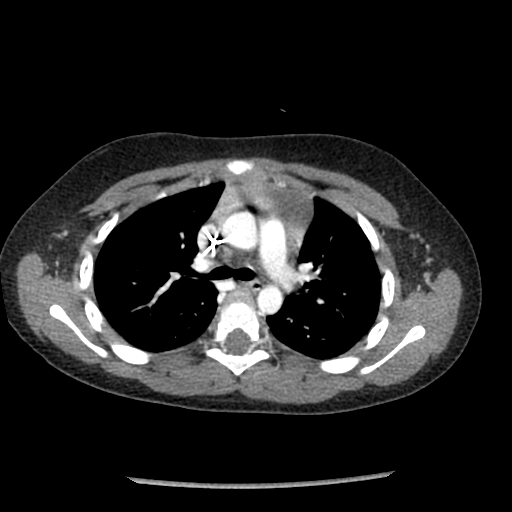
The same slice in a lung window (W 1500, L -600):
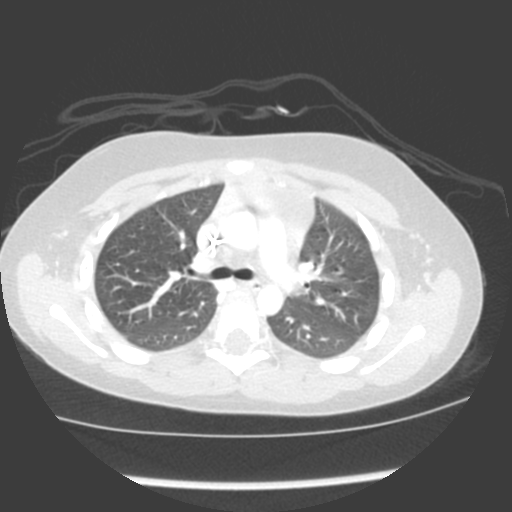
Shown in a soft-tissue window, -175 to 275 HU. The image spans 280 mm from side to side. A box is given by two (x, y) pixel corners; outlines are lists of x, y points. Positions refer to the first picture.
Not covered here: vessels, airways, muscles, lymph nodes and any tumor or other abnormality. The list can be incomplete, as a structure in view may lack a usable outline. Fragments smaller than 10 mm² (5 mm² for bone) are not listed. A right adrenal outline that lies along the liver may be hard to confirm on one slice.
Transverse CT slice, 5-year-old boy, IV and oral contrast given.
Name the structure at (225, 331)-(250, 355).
Spinal canal.
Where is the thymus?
Outline (246, 181) (263, 181) (272, 184) (279, 192) (279, 203) (274, 204) (258, 199) (245, 199) (235, 203) (225, 212) (220, 212) (218, 210) (218, 204) (225, 189) (231, 184).
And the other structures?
Right lung: outline (212, 184) (221, 184) (223, 188) (197, 230) (197, 251) (189, 266) (196, 274) (190, 277) (193, 280) (211, 273) (209, 281) (217, 292) (213, 316) (206, 327) (186, 343) (160, 351) (139, 347) (110, 323) (100, 307) (94, 288) (98, 255) (111, 232) (139, 210) (164, 198) with a hole (179, 231) (185, 235) (186, 246) (183, 249) (179, 246) with a hole (171, 270) (186, 275) (173, 283) (150, 310) (143, 308) (131, 312) (132, 308) (151, 298)
Esophagus: (246, 280)-(262, 291)
Left lung: outline (316, 200) (331, 205) (359, 227) (367, 239) (379, 274) (379, 300) (373, 321) (352, 345) (330, 357) (314, 357) (281, 341) (267, 319) (282, 308) (287, 297) (306, 294) (310, 290) (306, 284) (328, 279) (322, 274) (326, 256) (323, 253) (317, 264) (312, 259) (300, 260) (300, 251) (316, 214) with a hole (318, 295) (326, 301) (325, 304) (319, 306) (315, 303)
Skeleton: outline (54, 304) (57, 304) (61, 307) (84, 337) (95, 346) (103, 349) (106, 352) (106, 355) (101, 356) (98, 354) (84, 343) (67, 324) (52, 316) (49, 312) (49, 309); (79, 252)-(92, 288); (85, 299)-(101, 330); (92, 214)-(117, 242); (112, 344)-(146, 364); outline (214, 348) (217, 348) (226, 355) (242, 356) (246, 354) (248, 351) (251, 354) (256, 350) (262, 350) (268, 356) (247, 367) (239, 374) (235, 374) (226, 365) (222, 364) (208, 355) (207, 350); (216, 303)-(258, 344); (229, 162)-(251, 173); (322, 357)-(357, 373); (358, 214)-(379, 249); outline (416, 325) (420, 325) (425, 330) (422, 337) (407, 343) (391, 357) (371, 371) (367, 373) (361, 372) (363, 368) (371, 366) (385, 357); outline (382, 317) (384, 317) (387, 320) (388, 325) (379, 341) (374, 346) (367, 348) (366, 346) (368, 344) (369, 333) (372, 328) (382, 320); (382, 270)-(394, 305)
Outer skin contour: outline (152, 132) (214, 137) (333, 134) (373, 144) (393, 155) (457, 220) (476, 256) (481, 280) (480, 309) (471, 336) (459, 357) (441, 376) (410, 395) (371, 407) (322, 415) (214, 412) (163, 405) (102, 391) (53, 367) (22, 340) (10, 322) (1, 299) (1, 242) (27, 208) (85, 155) (113, 140)